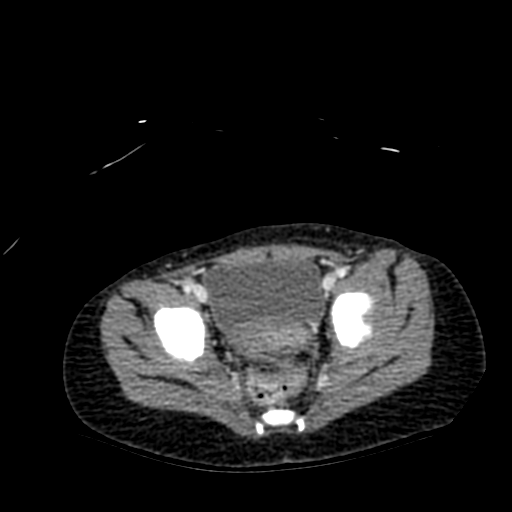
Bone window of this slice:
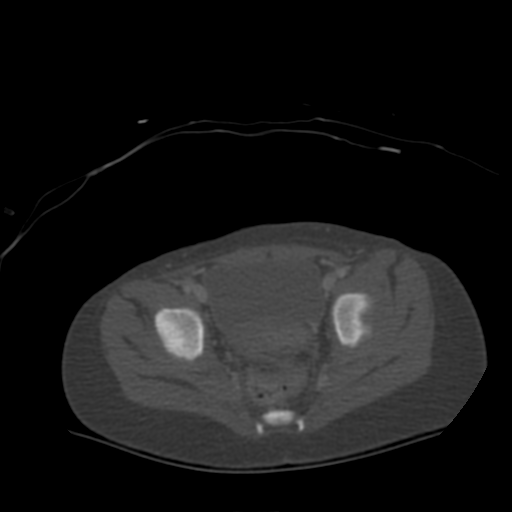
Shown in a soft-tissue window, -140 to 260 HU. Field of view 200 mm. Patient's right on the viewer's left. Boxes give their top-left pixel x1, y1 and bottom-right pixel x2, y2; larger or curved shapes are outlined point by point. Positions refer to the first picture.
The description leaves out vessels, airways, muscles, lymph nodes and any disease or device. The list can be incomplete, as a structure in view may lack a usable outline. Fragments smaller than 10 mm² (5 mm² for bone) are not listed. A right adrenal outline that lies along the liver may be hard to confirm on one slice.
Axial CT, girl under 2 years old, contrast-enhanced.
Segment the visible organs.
Urinary bladder: outline [272, 258, 300, 258, 317, 268, 323, 299, 320, 318, 308, 323, 275, 322, 240, 332, 222, 329, 214, 318, 203, 275, 216, 266]. The large intestine is at x1=224 y1=325 x2=309 y2=362. Rectum: x1=246 y1=366 x2=307 y2=406. Bones: x1=154 y1=307 x2=204 y2=361; x1=255 y1=425 x2=263 y2=435; x1=263 y1=409 x2=293 y2=424; x1=298 y1=421 x2=303 y2=431; x1=332 y1=292 x2=371 y2=347. Skin surface: outline [300, 221, 331, 223, 392, 238, 435, 256, 456, 275, 480, 323, 486, 365, 473, 391, 449, 423, 396, 441, 370, 455, 340, 463, 275, 472, 221, 473, 171, 465, 117, 448, 76, 416, 64, 391, 62, 353, 74, 317, 92, 295, 130, 269, 173, 250, 252, 226].